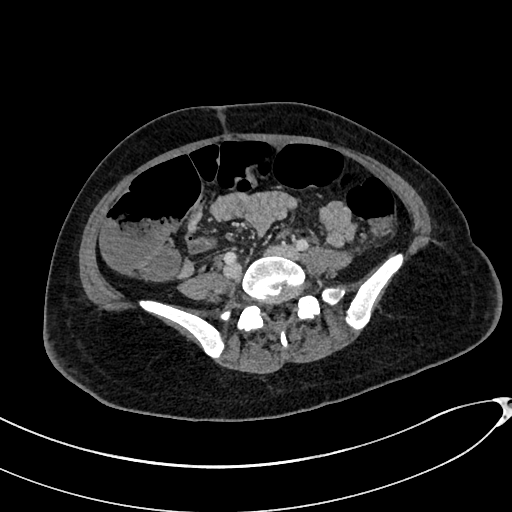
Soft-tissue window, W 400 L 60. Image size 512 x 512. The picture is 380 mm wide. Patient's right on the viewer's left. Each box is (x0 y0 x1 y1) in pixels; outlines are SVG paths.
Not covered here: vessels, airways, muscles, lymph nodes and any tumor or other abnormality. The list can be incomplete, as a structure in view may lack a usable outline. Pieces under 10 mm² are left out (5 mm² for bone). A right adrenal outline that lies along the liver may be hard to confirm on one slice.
Axial CT image, girl aged 15, with contrast.
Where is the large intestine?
Outline M183 152L188 154L197 171L203 191L178 229L170 234L181 255L176 276L169 281L154 282L115 271L102 257L98 245L104 215L137 173Z; outline M228 139H261L276 148L289 142L330 146L345 156V169L352 173L353 178L346 186H339L336 181L322 188L293 190L266 176L258 179L257 186L246 193L224 190L216 183V174L220 141Z; outline M369 175L380 178L390 188L395 199L397 227L394 232L386 236L378 237L372 235L369 228L354 215L345 202L346 191Z.
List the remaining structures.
Small intestine: outline M185 257L189 258L193 263L194 271L192 275L189 277L182 280H178L177 276Z; outline M204 194L206 197L203 203V214L194 234L199 237L215 236L218 239V243L216 246L210 249L191 254L188 253L186 250V243L184 239V235L187 231L186 224L191 211Z; outline M210 143H217L218 161L214 181L212 183H206L202 180L200 173L189 154V151Z; outline M266 190L285 191L296 197L298 203L296 208L290 209L283 219L274 221L260 239L253 226L246 219L240 217L216 221L209 212L211 204L220 194L235 192L250 195Z; outline M332 200H340L345 205L357 227V232L353 241L351 243L345 242L342 247L331 245L326 241V231L319 219V209Z
Skeleton: outline M142 301L157 302L170 306L197 316L208 323L218 332L220 340L223 344V348L220 354L217 357L209 355L204 350L200 341L188 329L169 318L145 309L140 304Z; (221 312 229 319); outline M252 305L259 308V315L262 319V325L261 327L252 328L249 330H245L243 328L240 329L238 326L240 315L245 308Z; outline M269 256H278L290 260L300 267L303 271L304 278L298 285L288 284L285 280L277 282L271 286L275 290L280 287V290L276 295L268 294L265 298L259 299L253 297L244 290L242 281L246 271L254 262Z; (280 332 287 346); outline M308 295L314 297L317 300L319 306V313L315 314L311 318H301L298 315V302L300 298Z; outline M334 288H339L342 291V296L332 304L324 300L322 294L325 290Z; outline M399 254L402 257L401 264L391 274L376 296L369 311V319L362 327L357 329L353 327L347 322L346 318L350 305L358 290L385 262Z
Outer skin contour: outline M262 102H297L343 116L388 140L434 175L460 209L473 241L495 271L501 289V311L497 323L480 343L444 363L349 399L293 415L257 421H188L133 413L105 405L67 379L52 363L44 345V300L50 264L60 230L76 197L108 153L148 122L184 108Z